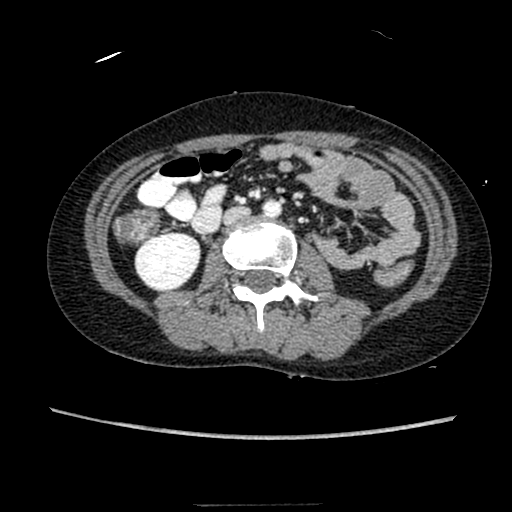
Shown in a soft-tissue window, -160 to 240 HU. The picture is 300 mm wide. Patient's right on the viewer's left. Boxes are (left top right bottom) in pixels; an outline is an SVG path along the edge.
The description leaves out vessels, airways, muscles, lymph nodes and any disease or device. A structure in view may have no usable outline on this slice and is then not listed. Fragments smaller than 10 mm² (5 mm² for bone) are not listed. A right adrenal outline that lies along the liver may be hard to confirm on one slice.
Pediatric CT, axial slice, 12 y, girl, with intravenous and oral contrast.
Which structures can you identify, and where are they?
- Large intestine: (113 206 161 245); (372 258 414 286); 7.6 cm²
- Right kidney: outline M166 233L183 234L195 239L200 254L195 269L182 284L171 289L160 290L150 286L141 278L135 266V258L144 243L151 238Z; 10.0 cm²
- Small intestine: outline M229 148H240L244 152L243 159L232 169L222 175H205L197 182L187 181L178 186L188 191L199 206L209 187L218 183L228 185L221 201L220 224L215 232L200 235L192 229L188 221H180L163 207H150L137 199L136 192L141 183L167 161L184 155Z; outline M279 142L349 154L366 162L372 170L381 169L389 174L394 188L413 206V226L422 235L417 251L385 266L370 259L357 269L338 270L332 266L308 237L309 233L336 238L338 246L352 254L370 244H377L396 229L378 206L351 210L320 198L296 178L298 174L311 170L296 156L289 159L293 169L288 172L279 171L277 161L261 158L258 152L261 145Z; 46.5 cm²
- Bones: outline M268 223L281 226L293 235L296 251L291 269L285 274L267 268L238 269L229 263L223 254V247L230 235L237 230L242 232L259 230L263 224Z; outline M288 282L296 285L305 294L314 296L315 299H311L303 295L295 301L289 295H285L281 299L269 301L263 308L262 328L258 326L255 306L250 301L240 299L234 292V288L236 286H242L250 289L253 292L262 294L273 288H278Z
- Skin surface: outline M259 90L321 98L396 124L432 148L465 183L487 228L491 277L477 318L450 349L428 363L393 375L360 381H326L257 366L182 369L140 363L99 347L66 318L50 287L46 246L56 209L80 171L109 144L159 116L206 98Z